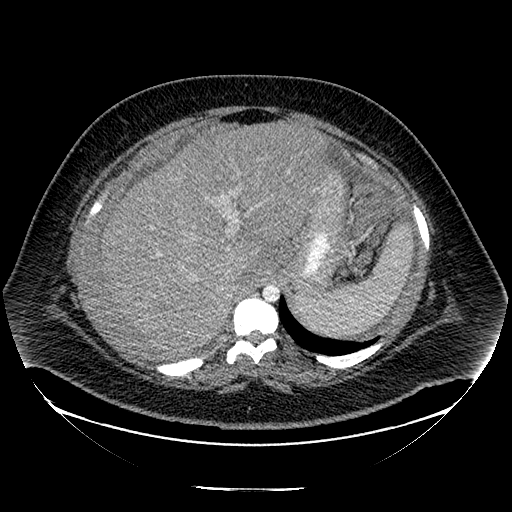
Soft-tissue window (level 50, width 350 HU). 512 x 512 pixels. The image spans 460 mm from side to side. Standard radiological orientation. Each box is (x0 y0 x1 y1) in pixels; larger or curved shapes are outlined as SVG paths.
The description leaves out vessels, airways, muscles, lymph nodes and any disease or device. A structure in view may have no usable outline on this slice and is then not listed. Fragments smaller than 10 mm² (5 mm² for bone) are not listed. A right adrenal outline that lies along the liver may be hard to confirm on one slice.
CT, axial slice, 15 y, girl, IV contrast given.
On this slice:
Liver: outline M279 121L295 122L311 129L323 151L318 188L293 245L263 278L230 304L221 327L207 342L180 357L149 355L104 285L100 242L107 222L138 180L162 167L206 129L223 124L245 126Z
Spinal canal: (247 330 265 344)
Stomach: outline M329 165L342 176L345 186L340 256L331 277L322 289L314 292L285 289L276 282L274 273L295 250L314 209L325 169Z
Left lung: outline M283 301L292 317L311 334L319 338L337 340L339 342H354L362 346L355 351L341 353L338 355L321 353L319 351H313L311 349L303 347L295 341L281 321L279 307L281 302Z
Spleen: outline M403 219L409 222L412 229V258L406 281L388 312L366 330L345 337L320 335L303 326L287 303L289 295L318 294L365 282L376 267L392 229Z
Skeleton: (91 203 101 213); (159 358 202 375); outline M269 338H271L274 341L276 347L272 350L265 352L257 363L250 355L243 352L239 353L232 363L228 362L227 353L238 341L242 340L248 342L255 348Z; (234 298 277 335); outline M379 344V347L371 355L351 366L343 368L330 366L317 359V356H323L327 358L345 356Z; outline M415 207L420 211L426 222V226L428 229L427 247L418 228V224L414 214Z
Outer skin contour: outline M214 74H273L333 82L359 92L387 109L421 142L462 204L507 294L504 317L492 354L471 383L454 381L429 387L379 411L337 423L301 429L237 431L191 427L138 415L25 364L11 330L2 290L37 206L62 161L87 127L126 97L172 80Z